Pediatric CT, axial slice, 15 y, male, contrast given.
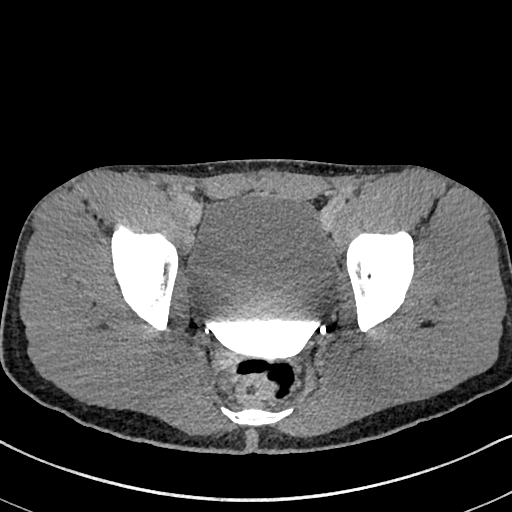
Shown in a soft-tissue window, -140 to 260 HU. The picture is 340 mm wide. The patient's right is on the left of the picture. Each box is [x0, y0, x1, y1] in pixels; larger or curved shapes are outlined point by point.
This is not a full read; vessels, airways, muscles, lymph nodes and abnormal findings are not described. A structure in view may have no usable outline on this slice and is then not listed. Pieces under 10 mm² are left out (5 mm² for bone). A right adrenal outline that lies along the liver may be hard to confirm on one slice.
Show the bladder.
Outline 256,193 299,198 315,209 341,280 334,307 324,316 305,346 292,357 255,357 232,351 193,316 190,308 187,264 206,206.
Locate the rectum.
Outline 239,357 294,363 299,371 290,396 282,403 272,407 239,408 230,405 222,394 220,376 223,369.
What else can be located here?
- Bone: outline 120,225 134,233 159,233 176,250 178,265 166,327 163,330 156,329 140,317 124,299 113,268 111,253 111,239; outline 223,407 233,412 240,412 245,409 260,409 272,413 277,413 290,408 292,410 289,414 273,423 251,425 239,424 234,422 221,410; outline 399,231 407,233 413,243 411,280 399,307 389,317 362,331 358,325 355,298 347,270 347,250 350,243 362,233 393,234
- Body surface (skin): outline 254,158 334,164 410,164 438,172 480,196 495,213 510,245 510,385 435,419 357,445 288,455 223,455 166,449 91,429 44,407 1,371 1,301 14,251 28,215 49,192 79,174 103,166 195,164